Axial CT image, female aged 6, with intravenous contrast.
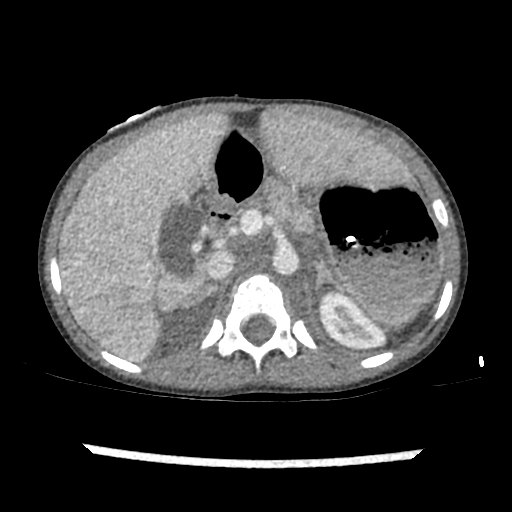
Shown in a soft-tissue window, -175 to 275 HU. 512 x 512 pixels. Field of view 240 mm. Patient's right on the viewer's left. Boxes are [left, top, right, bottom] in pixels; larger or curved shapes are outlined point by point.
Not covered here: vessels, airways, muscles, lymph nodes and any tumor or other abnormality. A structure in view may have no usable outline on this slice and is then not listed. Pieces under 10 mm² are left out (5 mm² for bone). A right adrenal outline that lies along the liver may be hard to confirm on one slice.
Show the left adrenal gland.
Outline 312,259 317,259 321,261 328,268 333,278 343,287 343,293 332,283 323,283 317,290 314,290 314,286 318,276 318,271 313,265 311,261; about 1.0 cm² on this slice.
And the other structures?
Liver: outline 213,113 226,113 229,121 213,142 205,181 185,197 165,205 157,220 152,243 157,269 167,280 176,284 189,282 198,274 201,259 207,263 205,282 181,303 158,315 159,338 143,361 124,359 92,339 79,326 69,308 58,261 58,239 63,222 88,178 114,154 159,128; outline 271,107 324,118 377,140 405,163 418,182 351,178 327,179 313,186 291,182 273,168 262,145 260,117 265,108; about 67.8 cm² on this slice
Gallbladder: outline 177,201 186,201 197,206 205,218 199,229 197,240 192,245 197,271 188,280 181,282 172,280 163,273 155,254 156,233 162,215 170,204; about 6.6 cm² on this slice
Right adrenal gland: outline 213,279 222,280 226,283 225,287 220,293 215,295 208,295 194,307 188,309 184,309 182,307; about 1.1 cm² on this slice
Duodenum: [209, 203, 239, 238]; about 1.7 cm² on this slice
Stomach: outline 229,129 241,130 250,135 259,146 268,168 268,178 259,194 248,205 239,209 220,205 214,200 211,191 210,170 214,148 222,133; outline 332,181 409,184 419,188 426,198 443,243 442,273 427,305 400,327 386,329 372,318 332,266 313,205 319,188; about 39.3 cm² on this slice
Spinal canal: [241, 313, 275, 344]
Pancreas: outline 272,176 277,177 286,183 302,200 314,222 315,228 312,233 303,234 294,230 276,217 266,206 262,198 262,191; about 3.9 cm² on this slice
Left kidney: outline 330,292 336,292 350,298 385,334 386,342 373,349 358,349 343,345 331,337 322,324 319,312 321,298; about 5.5 cm² on this slice
Skeleton: [50, 262, 61, 290]; [103, 352, 138, 371]; outline 256,275 265,276 279,289 290,322 292,324 302,322 313,341 312,347 297,341 295,352 291,356 279,348 273,348 257,362 248,352 241,349 222,354 215,343 206,347 203,345 213,323 216,320 222,323 226,320 238,287 with a hole 258,312 267,314 276,328 265,343 254,346 242,335 239,325 244,319; [363, 353, 390, 367]; [433, 200, 447, 223]; [436, 283, 451, 315]
Outer skin contour: outline 212,96 297,98 346,106 392,124 426,154 457,206 465,235 467,275 461,302 451,325 424,358 392,377 348,391 251,394 197,400 165,396 110,379 88,365 69,346 48,311 38,273 40,231 58,183 87,147 122,121 132,121 138,117 137,114 158,106